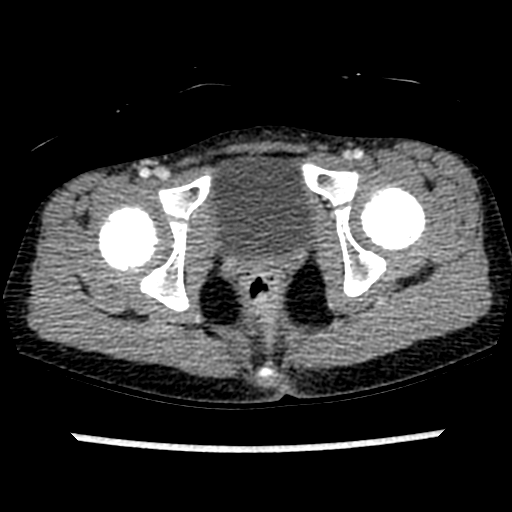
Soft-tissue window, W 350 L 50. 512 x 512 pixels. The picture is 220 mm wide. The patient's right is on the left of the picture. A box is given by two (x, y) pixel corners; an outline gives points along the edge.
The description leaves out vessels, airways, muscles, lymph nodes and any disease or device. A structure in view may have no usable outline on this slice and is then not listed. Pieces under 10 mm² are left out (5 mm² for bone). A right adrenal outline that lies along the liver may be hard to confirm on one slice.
Pediatric CT, axial slice, girl aged 4, with intravenous and oral contrast.
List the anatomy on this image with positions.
Right femoral head: outline (127, 208) (138, 208) (150, 217) (155, 228) (156, 241) (152, 253) (141, 266) (128, 271) (120, 271) (104, 258) (99, 247) (98, 233) (101, 225) (110, 214); 5.4 cm². The urinary bladder is at outline (252, 158) (283, 160) (294, 167) (301, 180) (310, 226) (303, 243) (291, 251) (232, 256) (224, 253) (218, 244) (211, 216) (212, 187) (227, 165); 15.5 cm². The rectum is at outline (258, 255) (270, 255) (281, 259) (286, 264) (290, 274) (289, 289) (284, 304) (266, 313) (245, 309) (238, 301) (233, 281) (234, 270) (238, 262) (244, 258); 5.2 cm². Left proximal femur at outline (383, 186) (404, 188) (416, 198) (423, 211) (424, 226) (421, 234) (416, 240) (404, 247) (390, 248) (382, 245) (367, 233) (362, 223) (361, 213) (364, 201) (374, 190); 5.8 cm². Other bones at outline (171, 221) (184, 223) (187, 228) (185, 233) (186, 248) (184, 251) (182, 280) (188, 306) (181, 311) (168, 307) (140, 289) (142, 279) (155, 269) (161, 267) (168, 260) (174, 249) (174, 237) (170, 227); outline (206, 175) (210, 178) (208, 192) (203, 201) (189, 214) (187, 219) (183, 217) (176, 217) (164, 210) (159, 197) (159, 192) (161, 190) (180, 187); (259, 367)-(269, 376); (302, 164)-(358, 205); outline (347, 206) (350, 207) (348, 227) (354, 241) (364, 250) (374, 253) (385, 261) (385, 270) (365, 291) (356, 296) (349, 296) (344, 291) (345, 266) (336, 226) (337, 220) (335, 211). Skin surface at outline (258, 125) (286, 125) (346, 136) (412, 138) (449, 148) (472, 162) (487, 180) (510, 230) (511, 271) (507, 299) (510, 303) (492, 343) (471, 357) (392, 385) (334, 397) (257, 404) (201, 403) (133, 391) (43, 363) (20, 348) (4, 309) (1, 291) (32, 215) (55, 188) (94, 168) (169, 152) (215, 134).